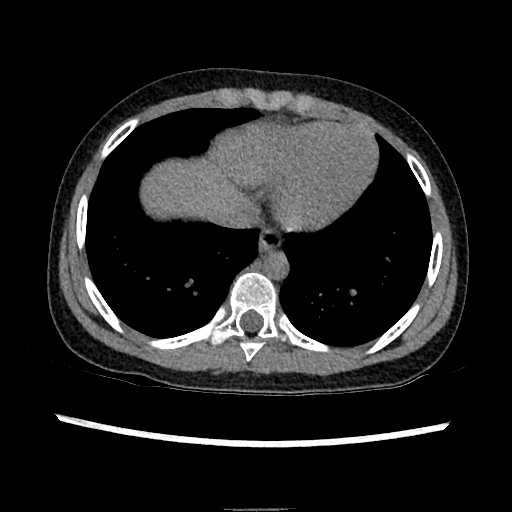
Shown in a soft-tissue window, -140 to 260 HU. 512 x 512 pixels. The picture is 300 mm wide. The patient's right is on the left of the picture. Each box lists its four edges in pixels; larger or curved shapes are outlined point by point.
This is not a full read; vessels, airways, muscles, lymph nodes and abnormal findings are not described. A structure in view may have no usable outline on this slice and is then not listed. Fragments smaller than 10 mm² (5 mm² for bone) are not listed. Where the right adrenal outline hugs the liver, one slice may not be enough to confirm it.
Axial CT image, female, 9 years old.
On this slice:
[{"structure": "spinal canal", "location": ["outline (248, 310) (254, 310) (261, 315) (263, 319) (263, 324) (259, 329) (254, 331) (248, 331) (240, 325) (240, 316)"]},
{"structure": "right lung", "location": ["outline (191, 108) (247, 108) (258, 114) (216, 131) (199, 151) (185, 155) (169, 153) (153, 160) (137, 180) (137, 205) (145, 218) (159, 226) (214, 224) (232, 230) (254, 230) (257, 233) (257, 252) (235, 274) (223, 300) (206, 323) (180, 335) (155, 337) (123, 321) (100, 292) (86, 252) (88, 203) (104, 161) (121, 142) (147, 122) with a hole (189, 277) (194, 279) (194, 284) (185, 288) (183, 283)"]},
{"structure": "left lung", "location": ["outline (378, 137) (407, 163) (425, 197) (431, 227) (427, 270) (413, 302) (380, 335) (356, 345) (331, 345) (297, 329) (280, 302) (282, 285) (290, 273) (290, 261) (284, 246) (290, 234) (310, 236) (330, 228) (362, 199) (376, 181) (380, 168) with a hole (350, 287) (358, 291) (355, 298) (347, 292)"]},
{"structure": "heart", "location": ["outline (296, 118) (333, 120) (359, 126) (374, 137) (378, 149) (376, 170) (359, 197) (330, 223) (310, 231) (287, 230) (270, 222) (219, 171) (208, 154) (210, 143) (222, 132) (255, 122)"]},
{"structure": "esophagus", "location": ["outline (266, 228) (270, 228) (277, 231) (281, 237) (280, 244) (274, 249) (267, 249) (261, 246) (261, 233)"]},
{"structure": "liver", "location": ["outline (199, 156) (206, 157) (255, 208) (259, 213) (255, 224) (231, 227) (200, 217) (160, 220) (145, 211) (140, 189) (147, 173) (165, 160)"]},
{"structure": "bones", "location": ["outline (83, 196) (85, 196) (87, 208) (85, 220) (85, 234) (83, 242) (80, 247) (78, 245) (76, 238) (76, 219) (77, 209) (80, 200)", "outline (86, 278) (95, 286) (116, 317) (121, 331) (115, 329) (104, 318) (94, 305) (86, 289)", "outline (131, 120) (136, 120) (136, 123) (129, 133) (106, 155) (102, 155) (104, 146) (112, 134) (125, 123)", "outline (251, 273) (265, 277) (273, 287) (275, 293) (273, 324) (277, 333) (276, 336) (262, 337) (258, 334) (263, 327) (264, 319) (260, 313) (250, 308) (243, 312) (239, 319) (239, 326) (243, 331) (241, 336) (233, 334) (219, 342) (213, 342) (211, 333) (206, 338) (176, 348) (163, 349) (152, 345) (153, 341) (181, 336) (208, 325) (220, 309) (224, 313) (216, 325) (222, 324) (232, 314) (230, 299) (236, 282) (241, 276)", "left=241, top=343, right=262, bottom=360", "outline (284, 315) (300, 333) (324, 345) (326, 347) (326, 350) (311, 350) (293, 343) (290, 340) (287, 333) (280, 326) (280, 319)", "outline (416, 305) (419, 307) (417, 313) (406, 328) (383, 347) (376, 351) (369, 352) (378, 340) (408, 311)", "outline (408, 155) (412, 156) (421, 165) (427, 174) (430, 184) (430, 192) (428, 194) (424, 191) (414, 174) (408, 162)", "outline (437, 233) (440, 234) (442, 240) (442, 257) (438, 273) (434, 281) (430, 284) (428, 279) (428, 267) (432, 252) (433, 241)"]},
{"structure": "skin surface", "location": ["outline (203, 68) (313, 74) (357, 84) (400, 106) (434, 141) (459, 191) (467, 230) (469, 266) (465, 301) (457, 329) (443, 354) (422, 375) (396, 387) (346, 393) (210, 393) (176, 389) (141, 377) (109, 372) (84, 361) (66, 345) (52, 319) (46, 282) (52, 215) (66, 167) (88, 131) (126, 96) (165, 76)"]}]